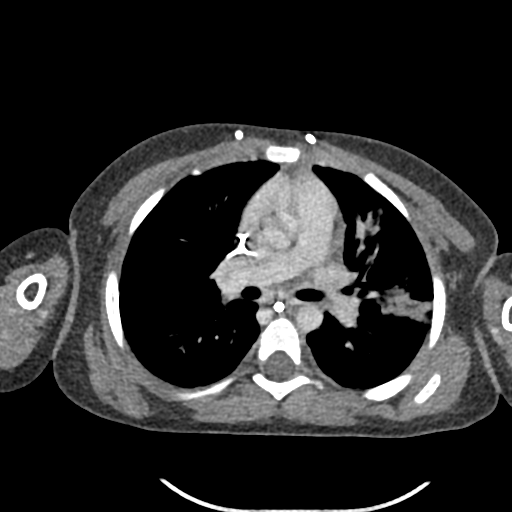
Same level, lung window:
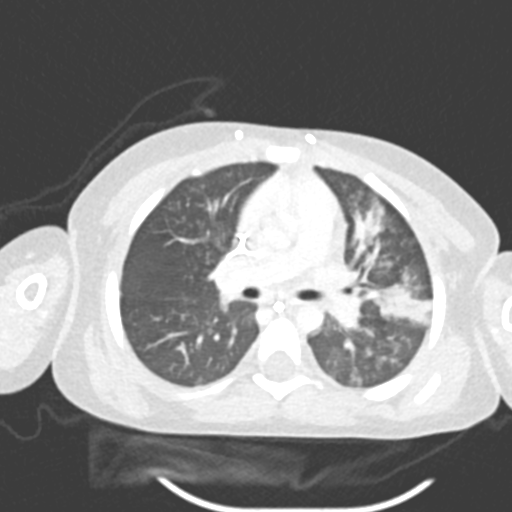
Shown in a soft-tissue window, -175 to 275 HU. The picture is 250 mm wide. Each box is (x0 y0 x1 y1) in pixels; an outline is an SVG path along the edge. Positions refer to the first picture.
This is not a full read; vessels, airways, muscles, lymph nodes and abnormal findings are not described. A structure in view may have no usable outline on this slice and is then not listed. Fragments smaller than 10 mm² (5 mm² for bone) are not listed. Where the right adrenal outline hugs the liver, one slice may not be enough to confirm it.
Transverse CT slice, 3 y, male, contrast given.
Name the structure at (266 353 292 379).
Vertebral canal.
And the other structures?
- Right lung: outline M259 160L273 164L274 172L243 204L232 246L207 277L214 282L224 310L229 303L244 300L242 292L246 288L258 290V295L251 301L257 307L254 317L259 332L226 375L192 387L171 383L153 373L136 356L122 326L120 280L128 248L145 218L181 180L201 176L220 166Z
- Heart: outline M294 170L312 174L329 191L343 220V242L337 265L321 280L308 285H277L258 278L246 265L238 242L239 225L252 196L275 176Z
- Esophagus: (262 293 293 315)
- Left lung: outline M364 299L374 300L385 315L422 322L428 328L417 352L397 375L372 387H347L321 369L306 338L321 326L327 314L345 329L355 328Z; outline M318 166L358 177L407 221L421 245L429 268L431 299H416L398 284L383 290L371 289L360 296L362 288L359 282H365L366 276L360 277L359 271L344 262L347 224L335 196L315 172Z with a hole M370 211L380 229L361 242L355 236V221L358 217L364 219Z
- Bone: (16 274 45 309); (106 274 121 342); outline M158 191H161L162 193L157 202L137 226L134 229H131L130 225L136 212L149 197Z; outline M229 379L231 380L228 384L218 391L212 393H203L195 396L193 395L204 392Z; (194 170 198 175); outline M256 375H261L267 380L278 383L291 380L298 376H303L308 381L291 390L278 399L261 387L254 380V377Z; (258 318 299 362); (267 146 299 161); outline M369 174L373 175L378 179L398 198L406 210L405 214H403L384 195L368 183L366 180V176Z; outline M404 375L409 376L408 382L393 395L384 399H370L366 395L368 391Z; (415 375 439 403); (430 279 445 344); (501 297 511 331)
- Body surface (skin): outline M210 122L297 131L321 130L372 138L410 152L454 182L485 213L499 241L511 253L510 404L500 401L478 421L448 431L411 437H308L172 433L112 421L75 403L56 383L51 363L26 385L1 391V246L42 228L67 232L68 218L80 195L121 154L161 132Z